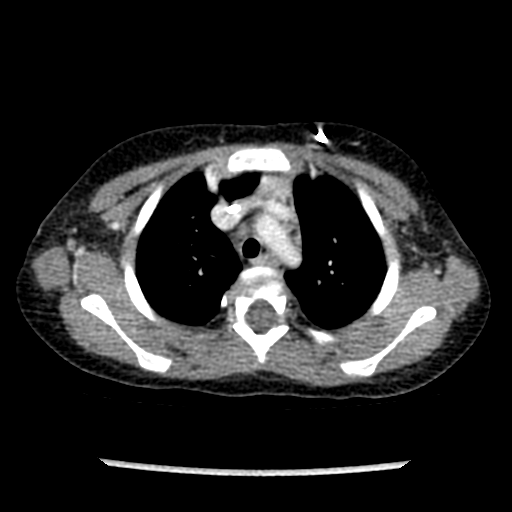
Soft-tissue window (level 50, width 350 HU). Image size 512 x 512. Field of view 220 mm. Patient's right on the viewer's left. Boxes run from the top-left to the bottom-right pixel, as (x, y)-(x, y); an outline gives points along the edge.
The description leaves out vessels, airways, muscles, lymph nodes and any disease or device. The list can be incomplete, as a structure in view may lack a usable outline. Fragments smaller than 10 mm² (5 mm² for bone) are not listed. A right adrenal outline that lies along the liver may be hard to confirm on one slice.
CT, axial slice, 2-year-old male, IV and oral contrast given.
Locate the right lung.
Outline (192, 174) (203, 178) (205, 191) (214, 198) (209, 203) (209, 221) (227, 239) (240, 265) (234, 279) (222, 292) (217, 309) (202, 323) (185, 323) (161, 313) (148, 300) (138, 279) (138, 247) (146, 227) (164, 197); (220, 176)-(257, 199).
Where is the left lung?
Outline (301, 178) (312, 183) (331, 178) (343, 186) (367, 218) (383, 257) (383, 278) (369, 304) (356, 317) (334, 327) (324, 327) (306, 314) (286, 278) (304, 262) (302, 225) (294, 196) (296, 182).
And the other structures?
- Spinal canal: (246, 301)-(276, 334)
- Esophagus: (254, 253)-(279, 269)
- Thymus: (260, 176)-(290, 198)
- Bones: outline (92, 294) (98, 295) (105, 302) (119, 328) (138, 347) (148, 353) (155, 356) (160, 356) (170, 361) (168, 367) (164, 371) (143, 367) (138, 361) (136, 353) (113, 327) (82, 307) (82, 299); outline (127, 265) (131, 268) (133, 272) (153, 319) (150, 319) (144, 315) (134, 305) (130, 298) (125, 285) (125, 271); (135, 189)-(160, 232); (228, 149)-(289, 171); outline (272, 282) (278, 284) (280, 287) (277, 295) (285, 297) (283, 312) (279, 314) (266, 299) (257, 297) (249, 304) (243, 315) (245, 324) (257, 335) (263, 335) (272, 328) (281, 325) (287, 326) (287, 330) (268, 348) (264, 354) (263, 361) (260, 361) (254, 349) (233, 327) (238, 320) (235, 303) (236, 298) (241, 296) (250, 298) (254, 294) (255, 290); (242, 266)-(273, 280); (312, 331)-(331, 341); outline (423, 306) (430, 306) (435, 310) (435, 315) (433, 318) (416, 326) (408, 332) (377, 362) (374, 370) (370, 374) (363, 375) (358, 373) (347, 373) (344, 371) (341, 364) (365, 360) (386, 348) (401, 333) (412, 314) (417, 309); (360, 190)-(384, 234); outline (392, 262) (396, 262) (397, 264) (398, 279) (396, 290) (387, 305) (380, 312) (375, 313) (373, 311) (373, 307) (382, 290) (386, 275)
- Skin surface: outline (278, 122) (344, 123) (368, 129) (400, 147) (424, 172) (481, 266) (489, 289) (485, 323) (468, 350) (450, 368) (418, 389) (386, 398) (230, 398) (179, 390) (145, 389) (109, 381) (72, 365) (38, 336) (18, 303) (18, 272) (41, 222) (97, 158) (127, 138) (165, 126)